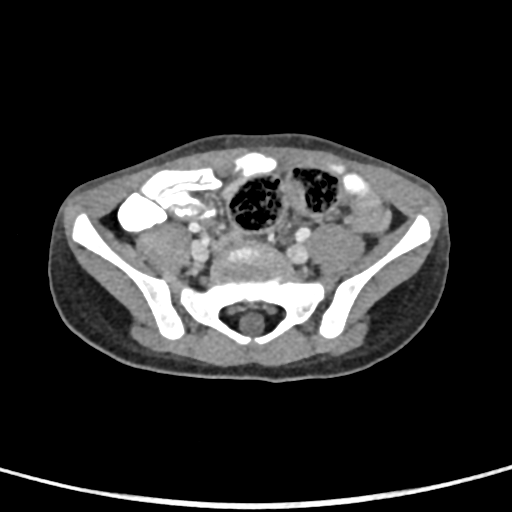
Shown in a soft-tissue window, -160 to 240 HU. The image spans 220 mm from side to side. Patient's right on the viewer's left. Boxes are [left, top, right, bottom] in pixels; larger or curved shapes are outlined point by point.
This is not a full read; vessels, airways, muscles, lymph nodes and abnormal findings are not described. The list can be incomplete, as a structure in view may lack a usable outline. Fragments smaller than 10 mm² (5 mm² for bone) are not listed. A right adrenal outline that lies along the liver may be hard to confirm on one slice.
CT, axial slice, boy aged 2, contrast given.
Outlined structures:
| Organ or tissue | Where |
|---|---|
| Small intestine | outline 253,152 274,159 277,165 271,171 260,171 245,177 225,199 222,199 216,190 196,190 188,194 215,208 216,213 202,222 193,219 177,222 163,207 139,191 140,186 160,170 222,166 238,156; [200, 224, 209, 247]; [329, 163, 345, 173]; [343, 172, 371, 195] |
| Large intestine | [117, 192, 167, 232]; outline 297,164 314,164 334,172 341,178 348,196 364,196 373,192 380,195 389,207 389,227 377,233 355,232 351,229 355,216 347,206 334,208 319,217 310,217 288,207 280,225 272,231 249,235 236,230 226,207 234,189 256,174 269,173 283,178 |
| Bones | outline 81,214 85,214 100,238 124,262 139,272 153,278 162,279 166,283 171,305 183,327 183,333 178,338 170,339 160,332 143,292 126,272 73,238 74,224; outline 276,279 279,284 288,282 320,284 323,288 323,297 304,321 292,325 264,343 259,343 255,339 272,332 286,317 286,310 281,305 262,299 250,301 244,298 221,307 217,314 218,319 231,330 250,339 247,343 239,343 214,327 195,319 181,301 181,293 185,288 203,294 217,285 264,283; outline 419,215 428,221 430,228 429,238 391,259 375,272 361,287 355,297 342,330 331,338 322,335 320,333 322,318 331,305 338,287 346,280 363,272 383,258 401,240 |
| Skin surface | outline 269,133 308,134 353,148 418,176 440,196 449,225 447,275 434,311 417,334 392,355 365,369 330,378 286,382 196,378 147,371 117,361 77,336 55,306 48,277 54,221 69,194 92,179 199,138 |